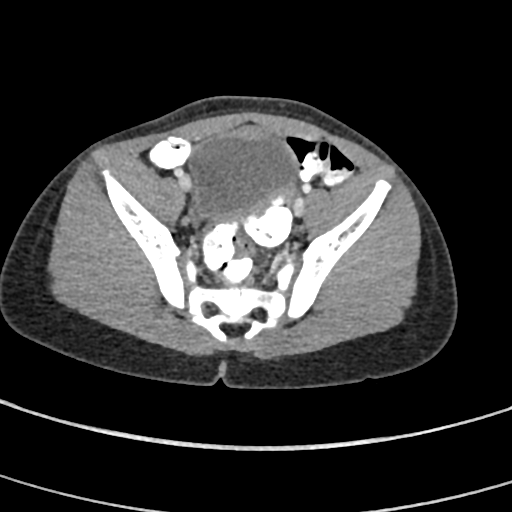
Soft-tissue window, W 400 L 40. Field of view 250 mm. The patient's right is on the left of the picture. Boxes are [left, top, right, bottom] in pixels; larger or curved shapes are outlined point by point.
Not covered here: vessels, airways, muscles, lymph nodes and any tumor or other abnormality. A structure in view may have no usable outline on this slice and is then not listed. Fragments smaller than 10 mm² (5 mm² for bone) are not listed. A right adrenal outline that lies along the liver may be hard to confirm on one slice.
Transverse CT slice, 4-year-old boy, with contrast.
On this slice:
- Small intestine: [150, 135, 190, 168]
- Large intestine: outline 292,184 295,184 295,196 290,202 292,220 287,238 272,247 258,245 254,250 251,268 241,281 222,281 204,262 201,249 203,228 216,219 233,218 252,212; [284, 134, 355, 186]
- Urinary bladder: outline 223,133 281,141 291,151 296,170 290,183 257,207 236,215 208,217 197,209 190,150 200,140
- Bones: outline 105,170 169,231 179,251 175,261 183,286 183,307 171,304 164,296 149,260 116,213 108,194 103,173; [186, 262, 195, 281]; outline 196,287 205,290 245,288 266,293 277,292 283,296 285,306 273,326 263,327 250,338 247,338 245,334 250,330 254,321 261,324 268,321 268,310 262,305 253,307 239,320 221,321 218,327 225,336 223,341 215,337 205,327 193,321 194,316 190,312 189,296 with a hole 204,300 213,301 222,310 223,314 206,319 200,309 200,304; [278, 264, 293, 290]; outline 379,180 387,182 390,188 372,221 332,266 309,307 301,315 291,317 288,310 294,284 303,265 304,252 317,237 340,224 354,212 373,191
- Skin surface: outline 224,95 277,97 313,106 379,146 416,185 444,236 457,290 453,330 432,358 397,375 309,391 240,391 220,386 166,385 80,365 26,339 1,321 1,257 28,210 52,178 80,152 106,136 190,102